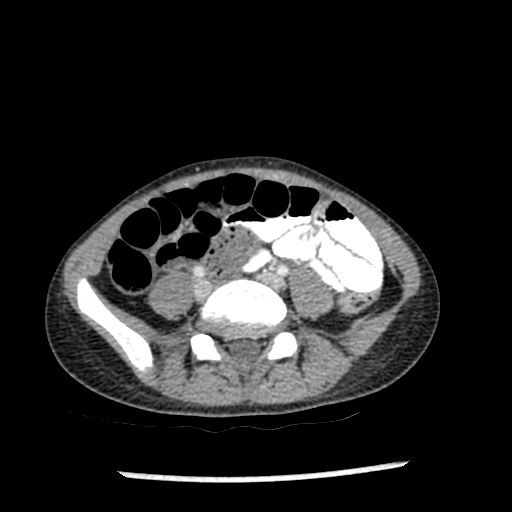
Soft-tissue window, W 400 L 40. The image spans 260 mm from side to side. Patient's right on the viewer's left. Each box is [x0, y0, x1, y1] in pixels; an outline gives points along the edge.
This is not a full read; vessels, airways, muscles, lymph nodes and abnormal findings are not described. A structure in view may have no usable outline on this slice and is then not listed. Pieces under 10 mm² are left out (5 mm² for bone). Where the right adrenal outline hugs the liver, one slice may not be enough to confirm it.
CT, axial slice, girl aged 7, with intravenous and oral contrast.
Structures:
- Small intestine: outline 226,171 259,172 302,182 346,206 361,220 377,243 383,261 380,287 375,291 340,293 303,265 278,257 243,276 242,267 262,247 262,241 247,227 228,225 215,235 200,262 166,267 141,295 128,295 117,289 106,269 105,254 123,218 155,194
- Large intestine: [204, 226, 261, 280]; [338, 291, 379, 315]
- Skeleton: outline 82,279 87,282 97,298 117,319 143,338 151,354 150,366 146,366 142,370 135,366 117,340 103,326 79,308 77,287; [191, 334, 220, 359]; outline 242,279 260,283 271,289 285,306 286,312 283,318 274,325 267,325 259,322 250,324 248,322 232,322 225,316 218,318 203,317 202,309 208,298 218,288; [268, 332, 296, 359]
- Outer skin contour: outline 254,156 289,160 330,178 386,213 418,245 435,276 439,315 433,336 417,362 395,382 366,397 273,416 206,418 163,415 110,400 79,383 56,359 45,328 48,287 65,252 115,206 169,172 196,162